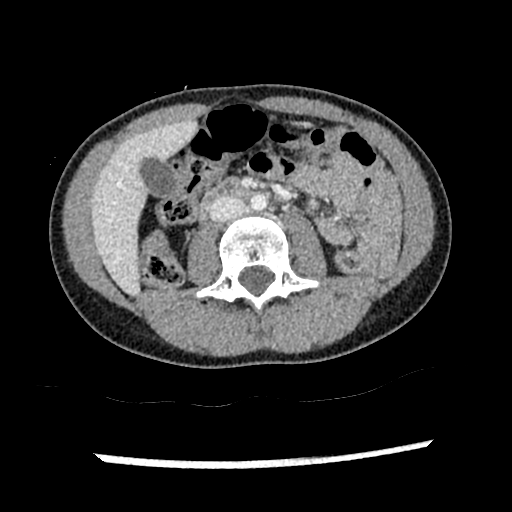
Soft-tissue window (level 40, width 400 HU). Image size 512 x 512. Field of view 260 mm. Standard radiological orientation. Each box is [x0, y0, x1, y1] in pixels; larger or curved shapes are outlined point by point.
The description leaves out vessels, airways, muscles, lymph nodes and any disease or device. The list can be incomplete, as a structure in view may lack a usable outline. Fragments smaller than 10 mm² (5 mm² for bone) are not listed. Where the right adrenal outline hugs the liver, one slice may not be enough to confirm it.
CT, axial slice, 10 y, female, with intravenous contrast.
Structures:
| Organ or tissue | Where |
|---|---|
| Liver | outline 180,121 197,123 187,141 171,156 161,159 148,155 137,167 137,176 147,195 136,225 140,291 136,296 130,295 111,277 98,251 92,220 94,189 104,167 128,138 |
| Gallbladder | [139, 156, 178, 195] |
| Duodenum | outline 232,177 237,177 239,179 238,185 241,188 254,191 249,201 245,202 237,197 228,194 220,195 216,197 209,206 210,218 207,221 201,223 199,220 199,215 202,200 206,193 217,184 |
| Small intestine | outline 272,123 297,132 298,146 305,151 334,150 352,130 373,145 382,162 395,175 403,199 399,252 395,269 389,277 366,275 367,260 358,249 328,241 318,231 314,220 331,217 336,212 336,205 330,198 303,193 292,184 250,173 248,160 267,137 |
| Large intestine | [140, 229, 185, 288]; [142, 202, 153, 213]; outline 229,103 249,104 269,115 263,139 247,153 234,158 225,175 201,193 198,216 194,222 162,226 157,218 156,205 173,194 180,185 178,172 169,161 192,138 209,111; [300, 126, 347, 150]; [335, 249, 364, 273] |
| Bones | outline 248,217 269,219 280,227 287,242 291,270 300,278 312,280 316,284 314,287 291,291 284,297 272,296 259,307 242,296 228,301 212,295 197,295 202,289 215,283 222,273 220,242 223,235 236,220 with a hole 256,264 266,266 275,274 275,279 258,297 252,295 237,280 239,272 245,266 |
| Skin surface | outline 255,84 304,86 351,98 391,119 418,144 441,180 451,218 449,255 435,291 419,312 395,331 365,347 322,361 223,368 188,367 138,355 112,343 96,332 74,308 60,284 52,261 50,210 66,164 96,129 148,100 191,88 |